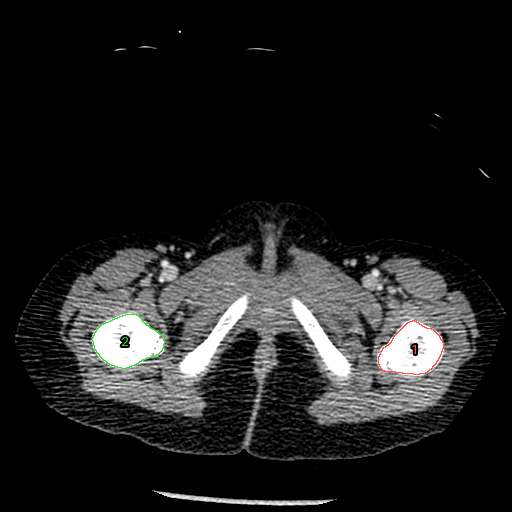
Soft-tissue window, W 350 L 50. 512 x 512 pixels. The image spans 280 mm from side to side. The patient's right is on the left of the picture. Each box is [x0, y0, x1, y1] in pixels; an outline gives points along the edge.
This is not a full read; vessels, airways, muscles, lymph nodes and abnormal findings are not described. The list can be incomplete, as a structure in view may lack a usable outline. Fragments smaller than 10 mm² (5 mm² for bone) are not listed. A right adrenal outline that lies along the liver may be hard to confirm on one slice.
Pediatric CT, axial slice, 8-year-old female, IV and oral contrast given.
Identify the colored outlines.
1: left proximal femur
2: right proximal femur
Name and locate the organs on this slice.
Right proximal femur at outline 133,313 164,337 163,348 155,356 143,359 126,368 111,365 103,360 94,349 92,341 94,332 105,322. The left proximal femur is at outline 412,320 433,329 439,335 443,342 443,348 438,360 425,373 413,374 382,370 378,364 380,351 407,322. The other bones are at outline 243,297 246,299 246,307 243,313 224,334 209,361 204,366 205,369 194,375 184,373 180,368 181,362 190,352 192,352 207,339 229,307; outline 294,300 297,300 305,306 332,345 345,357 350,365 348,367 349,372 346,374 347,377 335,374 325,364 326,363 318,351 315,343 293,310 292,303. The outer skin contour is at outline 250,201 292,202 305,206 320,215 347,242 406,240 445,250 466,262 487,283 501,306 497,338 471,393 441,430 410,445 370,457 272,461 244,454 188,455 165,451 127,437 76,425 48,404 22,359 16,339 22,312 48,270 71,250 109,237 134,232 163,232 197,238 226,211.